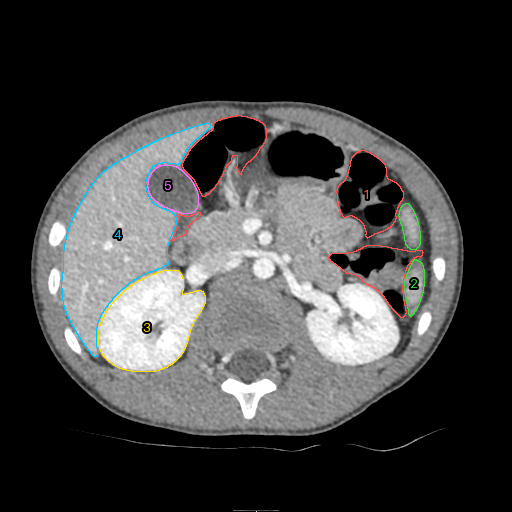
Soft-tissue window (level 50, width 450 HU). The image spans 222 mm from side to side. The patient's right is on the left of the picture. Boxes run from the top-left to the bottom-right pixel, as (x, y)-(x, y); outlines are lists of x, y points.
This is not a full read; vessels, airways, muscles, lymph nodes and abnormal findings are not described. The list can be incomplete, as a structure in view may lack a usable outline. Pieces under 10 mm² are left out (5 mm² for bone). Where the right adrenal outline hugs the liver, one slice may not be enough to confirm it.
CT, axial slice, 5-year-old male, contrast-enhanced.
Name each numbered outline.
1: large intestine
2: spleen
3: right kidney
4: liver
5: gallbladder
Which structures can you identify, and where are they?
[{"structure": "spinal canal", "location": ["(232, 349)-(267, 379)"]},
{"structure": "liver", "location": ["outline (204, 123) (211, 125) (189, 146) (180, 163) (158, 163) (146, 178) (146, 190) (151, 200) (176, 217) (167, 246) (168, 264) (130, 282) (112, 299) (97, 323) (97, 355) (93, 356) (72, 326) (62, 300) (63, 250) (72, 217) (95, 179) (112, 164) (160, 138)"], "area": "26.9 cm²"},
{"structure": "gallbladder", "location": ["(147, 164)-(198, 213)"], "area": "3.6 cm²"},
{"structure": "spleen", "location": ["(398, 203)-(420, 249)", "(404, 259)-(424, 316)"], "area": "3.0 cm²"},
{"structure": "stomach", "location": ["outline (290, 129) (314, 132) (341, 144) (348, 159) (344, 177) (338, 182) (327, 184) (311, 181) (290, 182) (273, 187) (258, 184) (242, 192) (237, 179) (243, 175) (245, 168) (267, 143)"], "area": "8.8 cm²"},
{"structure": "pancreas", "location": ["(189, 211)-(258, 252)"], "area": "3.6 cm²"},
{"structure": "duodenum", "location": ["(172, 235)-(205, 265)"], "area": "1.4 cm²"},
{"structure": "small intestine", "location": ["outline (299, 183) (322, 186) (339, 215) (342, 218) (352, 217) (363, 228) (359, 242) (347, 249) (332, 249) (319, 235) (311, 239) (313, 247) (341, 273) (341, 282) (333, 292) (307, 280) (298, 281) (293, 272) (292, 255) (276, 247) (276, 226) (265, 202) (275, 195) (279, 187)"], "area": "11.5 cm²"},
{"structure": "large intestine", "location": ["(172, 212)-(200, 240)", "outline (236, 115) (247, 116) (262, 122) (266, 128) (265, 142) (245, 165) (241, 175) (236, 168) (237, 156) (233, 155) (215, 187) (202, 196) (194, 180) (183, 169) (182, 162) (190, 148) (212, 129) (215, 121)", "outline (366, 245) (381, 245) (408, 251) (422, 250) (422, 255) (415, 257) (405, 271) (402, 291) (406, 313) (403, 317) (400, 317) (391, 308) (377, 290) (363, 282) (357, 275) (346, 273) (328, 258) (331, 253) (352, 252)", "outline (360, 150) (370, 152) (379, 158) (385, 164) (387, 177) (396, 182) (403, 191) (403, 198) (397, 208) (393, 224) (367, 238) (364, 226) (358, 219) (351, 215) (342, 216) (336, 193) (338, 185) (347, 175) (351, 157)"], "area": "20.9 cm²"},
{"structure": "right kidney", "location": ["outline (163, 270) (181, 273) (183, 294) (201, 290) (205, 295) (205, 303) (193, 322) (186, 346) (172, 364) (159, 370) (119, 368) (109, 362) (99, 349) (98, 330) (102, 317) (126, 288)"], "area": "14.5 cm²"},
{"structure": "left kidney", "location": ["outline (348, 283) (363, 284) (373, 290) (388, 307) (399, 331) (399, 341) (390, 353) (360, 365) (340, 365) (328, 361) (311, 341) (305, 325) (306, 315) (317, 309) (332, 316) (339, 324) (351, 326) (353, 322) (349, 309) (337, 296) (339, 287)"], "area": "9.7 cm²"},
{"structure": "bones", "location": ["(48, 268)-(60, 294)", "(49, 222)-(65, 246)", "(64, 329)-(80, 353)", "outline (228, 378) (232, 378) (247, 385) (265, 378) (273, 382) (276, 388) (273, 391) (264, 394) (258, 400) (254, 415) (250, 418) (246, 418) (244, 417) (240, 403) (236, 397) (233, 394) (224, 391) (221, 388) (221, 385)", "(418, 312)-(431, 334)", "(433, 258)-(444, 279)"]},
{"structure": "skin surface", "location": ["outline (200, 101) (293, 101) (344, 112) (413, 152) (441, 183) (455, 210) (462, 238) (462, 278) (453, 316) (439, 344) (406, 382) (328, 431) (295, 437) (197, 436) (132, 421) (89, 395) (60, 364) (42, 332) (32, 296) (32, 247) (44, 207) (60, 180) (94, 144) (125, 123) (155, 110)"]}]